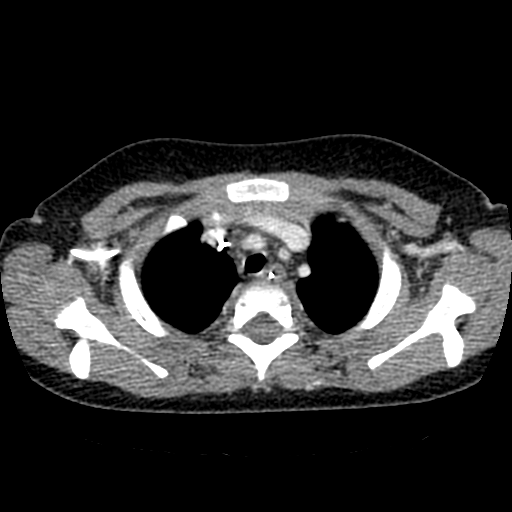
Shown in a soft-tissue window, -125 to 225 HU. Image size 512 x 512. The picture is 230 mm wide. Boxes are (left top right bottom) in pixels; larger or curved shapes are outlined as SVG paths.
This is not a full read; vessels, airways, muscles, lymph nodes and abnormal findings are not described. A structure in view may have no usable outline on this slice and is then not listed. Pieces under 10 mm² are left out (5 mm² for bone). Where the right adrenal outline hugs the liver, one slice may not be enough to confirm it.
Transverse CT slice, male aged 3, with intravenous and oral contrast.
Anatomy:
[{"structure": "right lung", "location": ["outline M190 226L197 227L198 241L202 246L230 259L235 272V282L216 315L203 327L193 331L161 315L145 290L146 268L157 247Z"], "area": "13.1 cm²"},
{"structure": "spinal canal", "location": ["(246 316 278 342)"]},
{"structure": "esophagus", "location": ["(260 263 286 281)"]},
{"structure": "left lung", "location": ["outline M323 223L349 230L368 256L374 271L373 288L367 306L351 324L339 330H330L319 324L306 308L298 290L300 283L310 278L315 271L312 256L316 245V229Z"], "area": "11.4 cm²"},
{"structure": "bones", "location": ["outline M80 297L83 299L86 309L104 325L108 332L119 343L120 347L113 344L100 342L96 339L82 337L71 328H60L56 325L55 320L58 314Z", "(69 341 90 378)", "outline M125 262H127L126 264L133 273L138 289L144 301L156 317L159 325L164 331L163 335L157 336L146 330L131 316L126 307L120 285L121 267Z", "(143 360 167 377)", "(166 215 185 231)", "(227 179 288 201)", "outline M287 333L295 334L298 337L297 340L270 361L265 369L264 376L262 379H260L258 376V370L255 366L256 365L254 361L241 348L229 341L228 339L231 334H239L249 338L256 344L267 345L283 334Z", "(233 288 292 329)", "outline M385 252H387L389 258L395 263L398 268L400 274L399 291L390 310L382 319L370 328H363L361 327V325L370 312V309L379 290Z", "outline M446 284L457 288L468 296L474 304L473 311L460 314L453 321L454 327L463 342L459 362L453 366L448 365L443 350V336L439 332H433L412 342L379 365L371 368L368 362L374 356L395 347L422 326L428 313L440 300L443 287Z"]},
{"structure": "skin surface", "location": ["outline M344 133L379 136L408 146L468 180L510 213V304L490 356L471 385L430 401L397 406L171 414L83 405L52 393L34 379L20 354L1 304V229L29 213L103 157L141 140L177 137L252 143Z"]}]